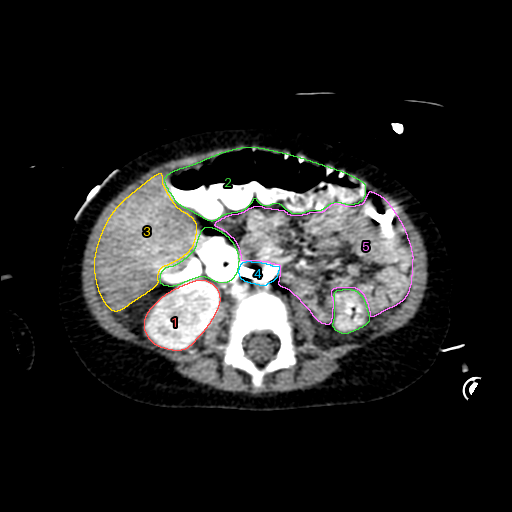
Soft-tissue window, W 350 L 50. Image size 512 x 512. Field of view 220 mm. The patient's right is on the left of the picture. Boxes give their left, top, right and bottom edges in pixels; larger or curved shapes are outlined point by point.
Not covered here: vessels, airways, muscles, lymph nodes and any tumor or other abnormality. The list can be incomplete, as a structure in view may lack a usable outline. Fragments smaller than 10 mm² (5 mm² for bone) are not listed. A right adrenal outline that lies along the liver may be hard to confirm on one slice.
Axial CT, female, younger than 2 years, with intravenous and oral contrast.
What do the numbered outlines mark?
1: right kidney
2: large bowel
3: liver
4: duodenum
5: small bowel
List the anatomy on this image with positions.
[{"structure": "liver", "location": ["outline (158, 173) (161, 173) (162, 183) (175, 205) (195, 221) (195, 239) (186, 254) (159, 270) (158, 282) (152, 289) (114, 311) (105, 304) (96, 284) (96, 247) (115, 208)"]},
{"structure": "duodenum", "location": ["left=238, top=261, right=279, bottom=285"]},
{"structure": "small bowel", "location": ["outline (369, 191) (383, 197) (392, 207) (405, 229) (413, 256) (407, 295) (396, 305) (374, 316) (370, 316) (366, 299) (358, 289) (337, 287) (331, 291) (331, 322) (321, 323) (295, 295) (278, 284) (278, 264) (241, 260) (234, 239) (214, 225) (225, 216) (253, 206) (284, 210) (291, 215) (321, 212) (334, 203) (354, 206) (361, 204)"]},
{"structure": "large bowel", "location": ["outline (204, 227) (212, 227) (221, 231) (233, 242) (239, 258) (237, 272) (234, 277) (227, 282) (217, 282) (199, 276) (173, 286) (160, 283) (161, 271) (165, 267) (178, 263) (194, 249) (200, 231)", "outline (241, 147) (282, 152) (340, 170) (362, 181) (365, 195) (358, 203) (334, 202) (321, 210) (302, 213) (291, 213) (278, 203) (262, 205) (254, 198) (245, 209) (212, 221) (174, 200) (164, 182) (167, 174)", "left=332, top=289, right=369, bottom=333"]},
{"structure": "right kidney", "location": ["outline (195, 280) (206, 280) (212, 283) (219, 292) (219, 305) (210, 323) (185, 349) (172, 350) (154, 344) (144, 330) (147, 312) (166, 293)"]},
{"structure": "bone", "location": ["outline (259, 293) (273, 296) (284, 305) (295, 361) (287, 367) (265, 371) (259, 385) (256, 385) (251, 373) (230, 363) (227, 364) (225, 357) (238, 305) (244, 298) with a hole (253, 329) (271, 329) (281, 340) (277, 357) (262, 372) (258, 371) (243, 355) (241, 339)"]},
{"structure": "body surface (skin)", "location": ["outline (256, 128) (300, 132) (380, 168) (417, 198) (439, 230) (452, 272) (448, 331) (438, 356) (428, 370) (401, 391) (364, 403) (285, 410) (164, 407) (135, 401) (113, 391) (84, 366) (74, 351) (61, 319) (59, 277) (74, 220) (90, 192) (116, 169) (164, 142) (199, 132)"]}]